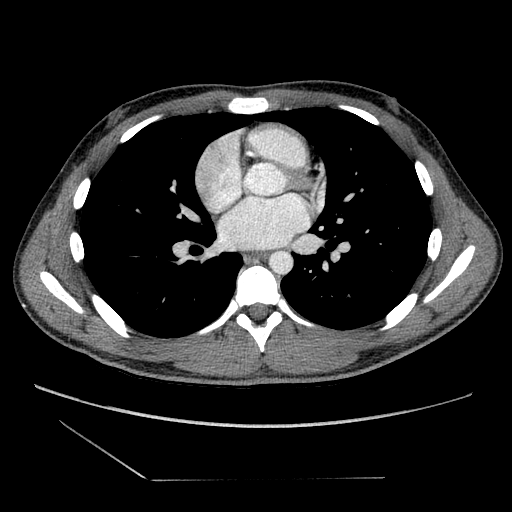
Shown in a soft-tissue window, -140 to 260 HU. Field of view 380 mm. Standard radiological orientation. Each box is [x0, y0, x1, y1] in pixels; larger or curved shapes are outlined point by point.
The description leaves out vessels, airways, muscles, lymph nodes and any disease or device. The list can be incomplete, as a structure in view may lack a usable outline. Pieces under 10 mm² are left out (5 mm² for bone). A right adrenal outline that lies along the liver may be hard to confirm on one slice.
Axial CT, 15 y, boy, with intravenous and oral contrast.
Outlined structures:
[{"structure": "spinal canal", "location": ["outline 255,303 261,303 267,306 267,314 261,320 255,320 249,314 249,306"]},
{"structure": "right lung", "location": ["outline 220,112 255,115 255,118 212,139 195,164 193,185 213,224 215,238 208,245 191,239 176,241 171,245 174,258 167,261 177,266 189,260 201,265 218,258 223,252 234,252 241,257 241,265 235,276 233,292 225,308 212,321 190,333 159,337 139,331 104,299 84,266 84,242 80,228 82,209 90,187 114,153 143,128 174,116 with a hole 173,177 178,182 177,197 168,189 with a hole 179,201 198,213 203,223 195,224 185,217 177,220 175,214 179,210", "[190, 246, 201, 255]"], "area": "130.3 cm²"},
{"structure": "left lung", "location": ["outline 301,108 341,110 382,130 412,164 427,201 431,230 423,266 396,305 382,317 358,327 337,329 317,323 298,312 282,292 282,279 294,267 294,256 316,254 321,248 326,248 328,241 311,231 326,205 328,175 322,156 297,129 281,121 267,120 264,116 267,112 with a hole 350,191 356,194 345,204 342,200 with a hole 336,212 344,218 342,224 335,222 333,214 with a hole 346,240 352,245 350,250 331,264 327,273 324,272 321,261 340,241"], "area": "117.9 cm²"},
{"structure": "heart", "location": ["outline 261,122 283,124 312,146 324,166 324,203 309,229 296,235 287,246 271,250 249,248 228,251 220,244 214,222 196,188 196,166 211,142 229,132"], "area": "72.8 cm²"},
{"structure": "esophagus", "location": ["outline 251,249 263,250 266,253 266,259 248,259 247,252"], "area": "1.1 cm²"},
{"structure": "bones", "location": ["outline 41,272 47,272 55,278 61,287 74,299 82,309 81,313 75,311 65,302 55,296 46,287 40,277", "outline 73,233 76,233 79,236 83,247 83,256 77,261 74,259 72,255 69,243 70,236", "outline 85,179 89,181 89,187 83,203 81,206 77,208 74,206 73,199 78,186", "outline 95,295 106,303 120,317 125,328 125,332 127,334 126,337 120,335 115,331 107,324 99,314 92,299", "outline 153,116 158,117 142,127 125,141 121,141 122,135 127,130", "outline 253,266 261,266 270,272 277,284 279,298 285,302 293,314 308,322 309,325 297,322 283,311 277,303 262,303 257,301 248,305 239,305 221,325 203,332 203,329 217,321 227,310 230,303 233,300 236,300 238,278 243,271", "outline 235,98 264,98 268,105 264,110 258,112 235,112 229,108 229,104", "outline 274,312 278,312 281,315 281,320 272,328 265,341 264,349 263,351 261,351 253,336 245,328 242,327 237,322 236,319 240,314 244,314 250,320 251,325 254,328 264,327 267,323 267,319", "outline 341,106 350,106 361,109 371,114 378,122 372,123 359,115 344,109", "outline 411,294 416,295 416,300 413,307 395,325 390,328 383,329 388,323 388,314 406,297", "outline 417,162 423,165 430,177 432,183 432,192 430,194 426,193 422,187 415,167", "outline 471,245 474,247 474,250 472,257 466,268 434,298 425,302 424,300 426,296 444,280 457,258 463,251", "outline 435,229 439,230 442,237 439,251 436,257 432,259 428,254 428,241 431,233"]},
{"structure": "skin surface", "location": ["outline 300,80 347,82 382,92 399,102 435,136 493,223 501,242 502,259 497,278 471,314 430,343 365,373 316,383 266,383 247,387 168,383 124,373 62,345 34,323 14,288 16,252 40,200 74,148 93,126 122,104 165,88 188,84 261,86"]}]